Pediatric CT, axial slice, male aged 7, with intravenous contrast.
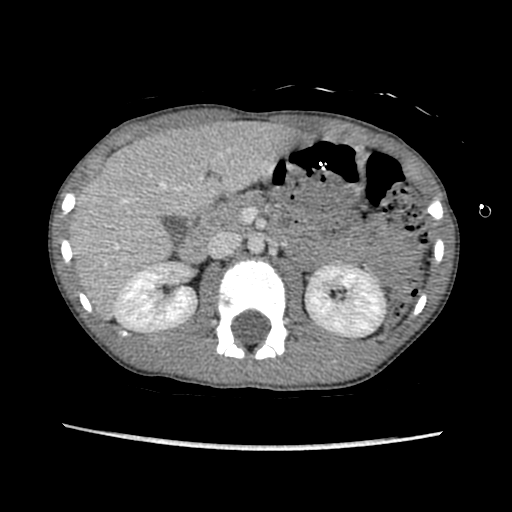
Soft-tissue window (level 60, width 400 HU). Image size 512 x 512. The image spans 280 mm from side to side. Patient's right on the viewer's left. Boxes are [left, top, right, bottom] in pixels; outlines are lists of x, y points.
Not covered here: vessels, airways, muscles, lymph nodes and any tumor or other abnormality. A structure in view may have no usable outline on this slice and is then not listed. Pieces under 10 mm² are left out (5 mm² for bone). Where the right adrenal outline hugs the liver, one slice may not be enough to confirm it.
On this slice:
- Spinal canal: outline 247,312 258,313 267,320 267,331 264,337 259,342 247,343 238,338 234,332 235,320 237,317
- Liver: outline 224,121 272,122 311,135 287,149 251,182 193,215 187,217 175,211 165,211 160,221 171,241 171,252 141,266 127,277 111,302 110,316 104,316 84,290 72,248 72,216 84,186 109,157 129,144 178,128; about 61.6 cm² on this slice
- Gallbladder: outline 168,215 176,215 185,220 188,229 187,233 184,236 175,237 168,232 164,224 164,218; about 1.3 cm² on this slice
- Stomach: outline 319,138 347,140 355,144 362,155 363,173 359,192 354,202 342,211 324,213 293,207 273,198 261,184 268,170 284,154; about 17.7 cm² on this slice
- Pancreas: outline 242,193 252,194 255,197 255,202 251,205 241,207 236,213 235,218 241,225 240,230 235,231 213,227 208,219 209,209 213,205 226,198; about 3.3 cm² on this slice
- Duodenum: outline 203,212 207,213 205,244 201,255 195,257 185,253 182,250 182,244 190,229 192,219 196,215; about 2.4 cm² on this slice
- Small intestine: outline 271,203 318,215 353,211 364,223 380,223 401,234 421,252 420,267 389,286 354,262 300,266 290,259 268,229 267,209; about 21.7 cm² on this slice
- Large intestine: outline 371,146 395,157 412,179 427,219 428,243 424,250 388,223 380,220 363,220 358,215 356,208 364,183 366,149; outline 420,270 423,271 424,277 413,302 400,320 391,329 386,330 384,328 384,325 388,314 389,296 392,289 404,278; about 16.6 cm² on this slice
- Right kidney: outline 159,261 177,262 188,268 187,276 177,283 191,288 195,293 195,311 189,319 168,329 154,332 127,329 118,322 113,312 118,292 134,274; about 13.6 cm² on this slice
- Left kidney: outline 328,264 355,266 378,283 385,297 386,311 376,329 358,337 342,337 326,331 310,317 305,304 308,281 318,268; about 14.4 cm² on this slice
- Skeleton: [61, 240, 72, 261]; [62, 194, 75, 213]; [80, 293, 91, 311]; outline 249,260 268,264 281,280 284,289 282,314 286,331 283,340 284,350 272,358 258,359 255,356 265,343 272,327 269,318 254,308 241,311 230,321 233,342 243,351 243,356 235,358 217,351 217,328 221,320 218,307 220,304 228,307 231,303 229,299 221,297 224,295 220,291 222,280 229,269; [414, 295, 426, 314]; [427, 201, 442, 219]; [434, 240, 443, 260]
- Outer skin contour: outline 196,103 216,103 251,111 316,110 350,116 400,138 428,163 439,178 459,231 459,255 453,286 433,322 373,377 335,390 274,391 217,389 140,375 107,355 73,316 54,279 48,252 50,211 60,186 88,150 117,125 155,110